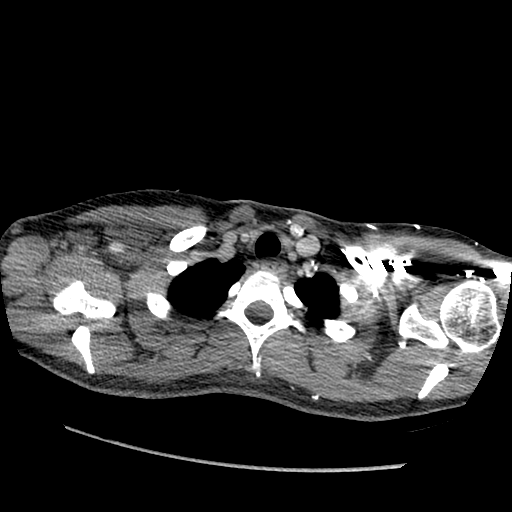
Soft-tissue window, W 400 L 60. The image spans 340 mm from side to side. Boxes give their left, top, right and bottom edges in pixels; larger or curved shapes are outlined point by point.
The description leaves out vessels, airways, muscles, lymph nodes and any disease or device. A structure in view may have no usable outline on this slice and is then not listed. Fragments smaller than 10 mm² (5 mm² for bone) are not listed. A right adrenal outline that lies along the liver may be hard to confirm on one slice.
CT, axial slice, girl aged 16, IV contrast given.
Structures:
Spinal canal: left=245, top=300, right=273, bottom=323. Right lung at outline (211, 258) (222, 263) (237, 259) (244, 266) (243, 273) (229, 287) (223, 302) (209, 315) (198, 317) (182, 313) (168, 299) (168, 290) (171, 283) (189, 267). Left lung: left=295, top=274, right=337, bottom=324. The esophagus is at left=261, top=259, right=288, bottom=272. Bones: outline (76, 280) (83, 284) (84, 289) (92, 297) (106, 300) (114, 306) (115, 310) (111, 317) (90, 318) (86, 317) (80, 311) (63, 314) (54, 307) (53, 300) (56, 295); outline (80, 326) (85, 326) (89, 330) (90, 334) (89, 350) (92, 365) (94, 368) (93, 372) (91, 373) (88, 371) (85, 360) (81, 353) (72, 342) (72, 336); left=147, top=292, right=170, bottom=317; left=166, top=261, right=187, bottom=275; left=170, top=226, right=205, bottom=252; outline (258, 271) (272, 273) (278, 279) (279, 291) (282, 295) (286, 286) (293, 289) (301, 306) (296, 307) (285, 300) (283, 301) (287, 313) (292, 315) (291, 318) (299, 323) (302, 330) (290, 324) (269, 335) (259, 347) (256, 354) (256, 357) (259, 358) (259, 366) (254, 368) (252, 349) (245, 332) (226, 316) (219, 318) (217, 316) (219, 312) (230, 309) (237, 297) (236, 294) (232, 296) (229, 294) (231, 287) (238, 282) (241, 287) (250, 276) with a hole (257, 299) (262, 299) (268, 303) (274, 312) (272, 319) (262, 326) (253, 325) (243, 312) (248, 304); left=256, top=372, right=259, bottom=375; left=325, top=320, right=354, bottom=342; left=340, top=283, right=358, bottom=303; outline (347, 246) (361, 252) (365, 256) (374, 275) (369, 278) (358, 275) (357, 271) (348, 261) (346, 255) (342, 251) (342, 249) (345, 249); outline (474, 280) (489, 288) (495, 298) (499, 325) (498, 335) (493, 342) (478, 352) (463, 352) (450, 337) (447, 338) (448, 342) (444, 348) (434, 348) (417, 338) (405, 338) (400, 334) (400, 318) (413, 304) (422, 317) (433, 319) (443, 331) (439, 308) (444, 297) (460, 284); left=399, top=342, right=405, bottom=348; outline (437, 363) (444, 363) (447, 365) (447, 375) (439, 381) (425, 396) (420, 398) (418, 396) (418, 393) (422, 388) (429, 373). Skin surface at outline (144, 189) (175, 190) (220, 200) (251, 200) (346, 221) (434, 226) (457, 232) (510, 256) (510, 298) (481, 376) (467, 398) (450, 409) (416, 417) (361, 422) (314, 415) (266, 399) (233, 393) (156, 400) (115, 397) (83, 389) (46, 371) (22, 354) (10, 326) (1, 296) (1, 233) (27, 216) (51, 212) (97, 196).